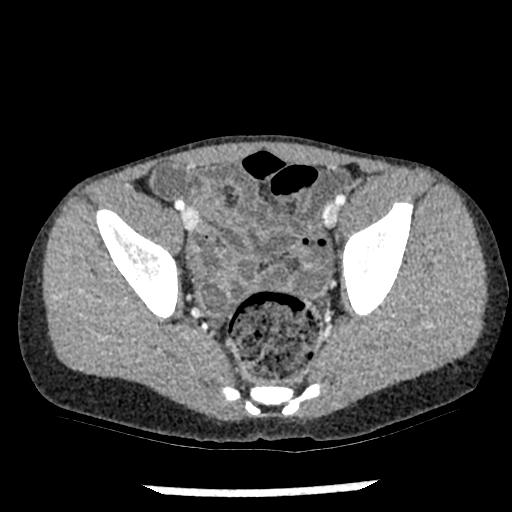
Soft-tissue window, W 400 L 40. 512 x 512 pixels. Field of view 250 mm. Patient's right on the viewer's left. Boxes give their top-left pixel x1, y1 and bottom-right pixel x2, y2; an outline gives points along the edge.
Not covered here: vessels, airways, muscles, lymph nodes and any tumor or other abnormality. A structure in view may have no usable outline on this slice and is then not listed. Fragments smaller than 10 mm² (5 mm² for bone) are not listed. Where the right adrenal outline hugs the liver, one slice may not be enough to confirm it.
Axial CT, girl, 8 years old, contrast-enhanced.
On this slice:
[{"structure": "small intestine", "location": ["outline [260, 149, 269, 150, 287, 162, 313, 165, 327, 171, 342, 167, 352, 175, 348, 190, 338, 193, 321, 210, 321, 221, 331, 240, 333, 262, 324, 313, 321, 316, 298, 293, 262, 287, 247, 293, 222, 325, 213, 329, 199, 308, 185, 252, 187, 237, 198, 225, 201, 214, 196, 207, 188, 206, 183, 198, 170, 200, 161, 197, 148, 186, 147, 179, 153, 167, 163, 160, 172, 161, 185, 170, 197, 170, 235, 161] with a hole [261, 182, 269, 186, 278, 201, 295, 199, 296, 211, 284, 215, 276, 213, 256, 194] with a hole [226, 185, 240, 190, 239, 200, 232, 207, 225, 206, 225, 195, 220, 192]"]},
{"structure": "rectum", "location": ["outline [265, 289, 282, 290, 301, 298, 313, 308, 319, 319, 320, 348, 311, 370, 299, 382, 256, 385, 244, 380, 236, 371, 226, 342, 228, 320, 247, 296]"]},
{"structure": "skeleton", "location": ["outline [102, 209, 115, 213, 136, 233, 163, 248, 173, 259, 177, 273, 178, 295, 174, 310, 169, 316, 164, 318, 156, 315, 113, 262, 96, 221, 96, 215]", "x1=223 y1=387 x2=239 y2=400", "x1=245 y1=402 x2=259 y2=414", "outline [313, 384, 317, 384, 319, 386, 319, 393, 314, 397, 302, 400, 299, 403, 298, 408, 291, 414, 284, 414, 282, 412, 283, 409, 289, 403, 288, 401, 282, 401, 278, 404, 266, 404, 254, 399, 251, 395, 251, 391, 255, 387, 277, 386, 290, 389, 292, 391, 290, 399, 293, 400, 298, 398, 307, 388]", "outline [396, 202, 412, 206, 410, 228, 401, 263, 383, 300, 369, 313, 360, 315, 353, 309, 347, 294, 343, 252, 352, 235, 380, 220]"]},
{"structure": "outer skin contour", "location": ["outline [236, 135, 301, 137, 418, 162, 446, 176, 476, 203, 493, 232, 510, 278, 510, 299, 489, 358, 471, 389, 441, 408, 350, 439, 253, 443, 209, 443, 157, 435, 68, 411, 44, 396, 22, 356, 18, 309, 30, 250, 54, 208, 69, 190, 93, 174, 191, 142]"]}]